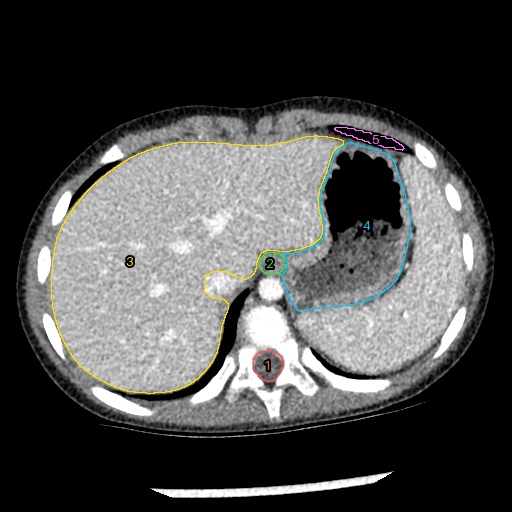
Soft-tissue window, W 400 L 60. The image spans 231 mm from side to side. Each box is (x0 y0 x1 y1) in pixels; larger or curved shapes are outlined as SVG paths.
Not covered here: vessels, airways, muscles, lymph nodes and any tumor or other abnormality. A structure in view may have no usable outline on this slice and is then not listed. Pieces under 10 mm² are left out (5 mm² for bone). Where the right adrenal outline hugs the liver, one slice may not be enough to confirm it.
Pediatric CT, axial slice, 4-year-old male, with intravenous contrast.
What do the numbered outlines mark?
1: spinal canal
2: esophagus
3: liver
4: stomach
5: left lung
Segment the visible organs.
Spinal canal: (252 351 283 381). Right lung at outline M242 293H244L245 295L237 312L233 342L223 356L219 368L212 373L201 386L197 388L195 386L203 380V378L216 363L220 355V349L222 347L224 333L226 331V319L228 313L232 305Z. Left lung: outline M335 127L354 128L356 130H362L364 132H370L372 134H378L380 136L392 138L401 144L404 148L402 150L395 149L393 147H383L373 143H369L367 141L357 139L351 135L341 133L335 130Z. The esophagus is at (259 252 285 274). The liver is at outline M314 135L343 140L331 155L319 189L322 234L313 244L300 249L262 252L254 273L246 279L225 271H213L206 276L204 290L212 297L224 299L228 309L217 352L197 379L171 391L134 392L110 385L78 364L66 347L54 317L52 260L62 224L95 182L128 158L171 143L269 145Z. The spleen is at outline M406 155L428 171L449 209L461 247L463 290L449 323L424 353L391 371L361 373L339 364L314 345L301 331L297 317L307 311L351 309L369 304L387 294L404 278L413 260L416 241L410 198L400 172V162Z. Stomach at outline M347 142L384 152L395 163L410 216V234L401 271L387 289L371 299L342 306L297 310L281 275L287 266L283 252L305 250L323 237L320 193L334 153Z. Bones: (37 246 50 282); (42 314 64 357); (52 191 71 225); outline M95 387H100L117 394L149 410L152 413L149 415L131 414L108 405L93 393L92 388Z; (101 145 123 162); outline M228 357H231L233 359L234 369L227 377L219 392L208 400L192 403L191 399L193 396L210 382L224 365Z; outline M261 306L273 307L282 315L289 337L297 344V360L317 387L314 393L307 395L292 383L277 385L276 380L284 367L283 356L273 347L256 346L252 357V370L262 382V385L257 388L267 392L281 390L279 414L272 417L265 402L251 387H241L237 391H231L232 382L240 366L239 351L244 347L255 345L246 332L245 318L252 309Z; outline M306 348L309 349L313 356L329 372L335 375L356 380H387L389 384L382 390H378L376 392H354L334 387L324 375L318 371L313 370L302 361V354Z; (415 143 435 167); outline M462 307L465 309V317L462 326L445 350L438 356L434 357L435 353L441 345L442 337L445 331L458 310Z; (445 184 461 210); (462 234 473 270). The skin surface is at outline M308 96L358 100L406 118L437 140L469 177L491 229L493 276L483 317L464 353L434 383L403 402L348 421L269 433L183 434L145 429L104 419L75 402L53 381L38 360L24 332L17 303L18 262L24 237L38 205L52 184L97 139L140 116L179 106L249 107Z.